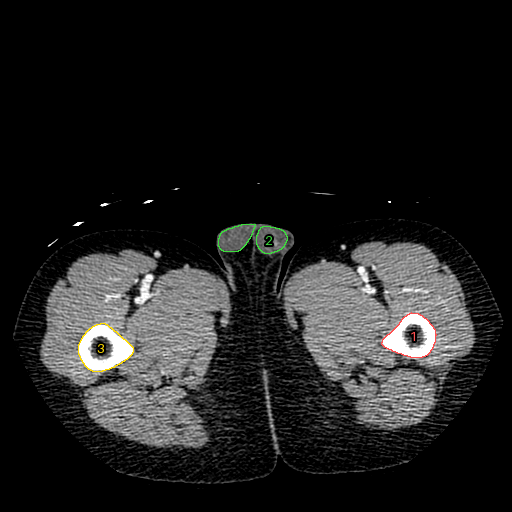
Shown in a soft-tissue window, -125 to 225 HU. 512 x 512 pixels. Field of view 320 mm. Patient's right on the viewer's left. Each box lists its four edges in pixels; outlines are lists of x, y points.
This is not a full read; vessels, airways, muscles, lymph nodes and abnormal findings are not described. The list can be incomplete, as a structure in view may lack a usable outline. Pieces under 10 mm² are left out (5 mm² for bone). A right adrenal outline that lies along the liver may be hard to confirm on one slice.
Transverse CT slice, male, 11 years old, IV and oral contrast given.
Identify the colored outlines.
1: upper left femur
2: gonads
3: upper right femur
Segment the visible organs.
[{"structure": "upper right femur", "location": ["left=78, top=323, right=133, bottom=371"]},
{"structure": "gonads", "location": ["left=218, top=224, right=255, bottom=251", "left=256, top=226, right=287, bottom=253"]},
{"structure": "upper left femur", "location": ["left=381, top=312, right=436, bottom=357"]},
{"structure": "body surface (skin)", "location": ["outline (372, 218) (418, 220) (451, 235) (480, 269) (500, 315) (499, 332) (491, 354) (461, 407) (425, 446) (393, 467) (318, 475) (280, 465) (259, 479) (227, 484) (168, 483) (133, 477) (104, 461) (72, 433) (36, 386) (18, 349) (15, 324) (30, 282) (58, 247) (84, 234) (117, 229) (153, 230) (179, 236) (208, 250) (224, 229) (235, 224) (276, 226) (302, 241) (332, 226)"]}]